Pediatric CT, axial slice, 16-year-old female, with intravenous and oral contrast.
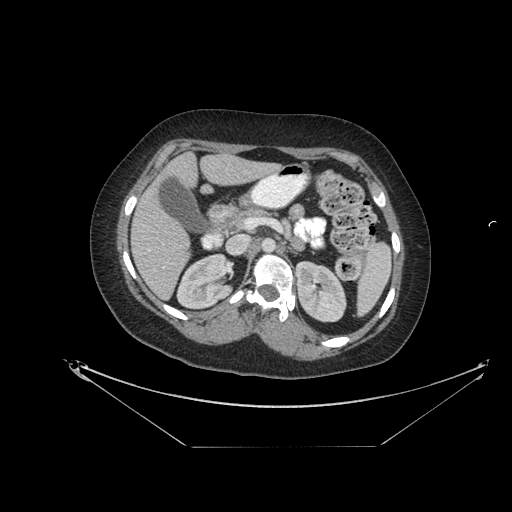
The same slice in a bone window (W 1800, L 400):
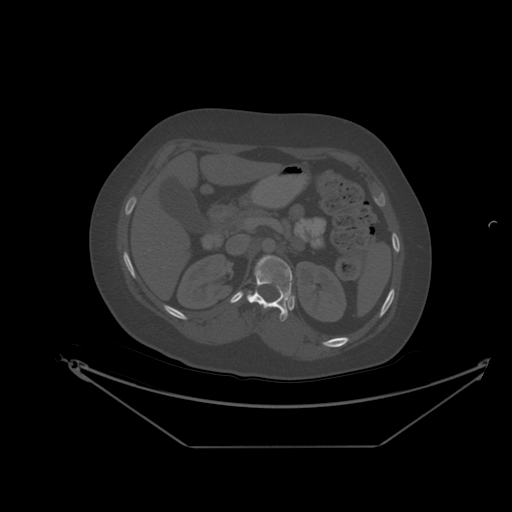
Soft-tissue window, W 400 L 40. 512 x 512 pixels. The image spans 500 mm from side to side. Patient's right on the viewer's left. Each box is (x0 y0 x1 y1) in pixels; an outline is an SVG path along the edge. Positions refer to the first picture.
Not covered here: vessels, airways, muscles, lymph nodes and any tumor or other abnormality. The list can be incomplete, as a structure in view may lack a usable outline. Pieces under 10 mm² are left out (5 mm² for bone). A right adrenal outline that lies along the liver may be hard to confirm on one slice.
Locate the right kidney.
At (176 253 232 308).
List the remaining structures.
- Liver: outline M189 150L193 152L197 165L195 186L187 187L172 174L164 177L158 188L161 208L183 226L190 248L189 258L177 277L170 297L162 300L146 285L134 261L131 249L132 221L146 188L174 157Z; (200 154 281 184); (200 183 213 193)
- Gallbladder: outline M169 176L175 177L194 196L199 211L208 223L207 228L204 231L194 232L186 228L170 215L162 206L159 195L160 187L162 182Z
- Small bowel: outline M214 203L232 204L240 209L231 219L224 224L223 230L225 236L220 247L218 249L208 250L202 247L200 239L207 230L210 223L206 214L207 210L209 206Z; (281 203 326 251)
- Duodenum: (225 221 239 234)
- Pancreas: outline M258 209L265 210L270 214L268 216H246L243 219V224L250 229H254V233L247 232L237 224L236 219L239 215L247 211Z
- Stomach: (239 163 312 209)
- Vertebral canal: (260 285 278 300)
- Left kidney: (295 261 345 321)
- Large bowel: outline M330 169L361 186L365 198L371 203V210L378 218L375 240L366 250L361 271L354 280H343L335 271L336 260L341 254L330 240L332 216L321 209L320 195L315 185V175Z
- Spleen: (357 241 391 316)
- Bone: outline M124 252L127 253L131 262L135 277L130 273L124 262Z; outline M133 196L136 199V201L131 211L127 214L125 212L126 203Z; outline M164 305L180 311L186 318L182 319L173 316L166 311Z; (230 291 243 303); outline M266 255L275 256L281 259L291 270V294L294 296V306L292 309L287 311V316L283 321L280 319V310L277 307L265 308L257 302H249L246 298L249 292L253 294L257 291L267 302H272L280 295L277 288L271 283L257 285L255 282L256 277L254 271L257 262Z; (322 337 348 347); (374 193 385 205); outline M391 289H393L394 291L392 302L381 316L379 313Z; (392 233 399 251)
- Body surface (skin): outline M201 108L334 116L366 129L390 152L421 207L431 246L429 286L423 309L410 336L392 357L370 367L311 379L236 375L193 367L165 355L138 341L117 321L104 301L92 271L90 222L94 205L112 171L148 131L170 116Z